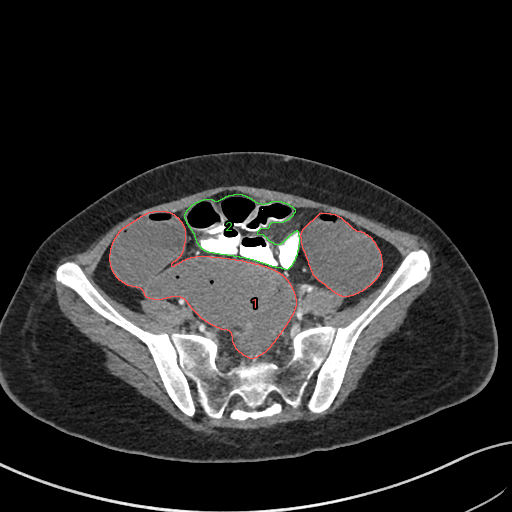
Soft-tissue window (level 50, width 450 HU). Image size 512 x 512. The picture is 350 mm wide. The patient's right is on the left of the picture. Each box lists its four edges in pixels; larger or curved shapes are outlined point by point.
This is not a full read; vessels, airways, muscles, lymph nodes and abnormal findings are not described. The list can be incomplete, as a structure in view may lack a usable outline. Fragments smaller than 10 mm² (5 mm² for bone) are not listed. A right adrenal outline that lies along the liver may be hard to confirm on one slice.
Pediatric CT, axial slice, female, 15 years old, with contrast.
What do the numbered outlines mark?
1: large intestine
2: small intestine
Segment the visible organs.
Small intestine: outline (233, 194) (245, 195) (262, 204) (281, 201) (295, 209) (287, 220) (272, 222) (268, 228) (261, 228) (257, 232) (279, 244) (291, 233) (298, 231) (297, 255) (288, 269) (244, 257) (208, 252) (198, 245) (184, 218) (186, 210) (200, 200) (217, 201)
Large intestine: outline (153, 211) (174, 214) (185, 228) (183, 251) (172, 266) (195, 256) (221, 257) (266, 266) (288, 280) (295, 294) (296, 306) (281, 333) (265, 352) (254, 358) (243, 355) (235, 348) (228, 330) (202, 319) (183, 298) (149, 298) (139, 287) (127, 285) (115, 276) (109, 261) (114, 238) (123, 227); outline (321, 212) (335, 214) (357, 231) (364, 232) (372, 238) (380, 251) (382, 267) (379, 275) (358, 293) (341, 296) (312, 274) (302, 248) (300, 234)
Bones: outline (419, 250) (424, 251) (429, 260) (425, 277) (395, 297) (364, 326) (353, 345) (337, 393) (328, 407) (319, 412) (313, 411) (309, 404) (318, 374) (330, 354) (331, 344) (309, 376) (310, 380) (295, 406) (277, 390) (270, 390) (260, 403) (253, 405) (246, 403) (239, 393) (233, 393) (221, 416) (214, 417) (206, 411) (196, 382) (186, 375) (194, 408) (188, 415) (168, 394) (147, 344) (97, 312) (73, 288) (56, 277) (60, 266) (75, 264) (123, 318) (146, 332) (167, 334) (180, 369) (180, 355) (172, 335) (192, 334) (209, 338) (216, 345) (215, 365) (230, 374) (242, 368) (287, 361) (294, 355) (294, 338) (311, 328) (333, 328) (333, 343) (338, 328) (348, 326) (359, 317) (382, 292) (406, 257); outline (274, 404) (278, 404) (281, 407) (281, 409) (279, 412) (269, 416) (262, 416) (256, 418) (247, 417) (242, 420) (231, 417) (231, 414) (235, 410) (241, 410) (244, 412) (261, 412)
Skin surface: outline (227, 152) (269, 152) (319, 162) (390, 192) (430, 218) (461, 253) (491, 309) (497, 335) (497, 358) (491, 377) (483, 388) (460, 403) (359, 443) (297, 457) (244, 463) (189, 463) (115, 451) (65, 433) (19, 407) (0, 386) (0, 319) (28, 264) (44, 241) (92, 203) (139, 174) (176, 160)